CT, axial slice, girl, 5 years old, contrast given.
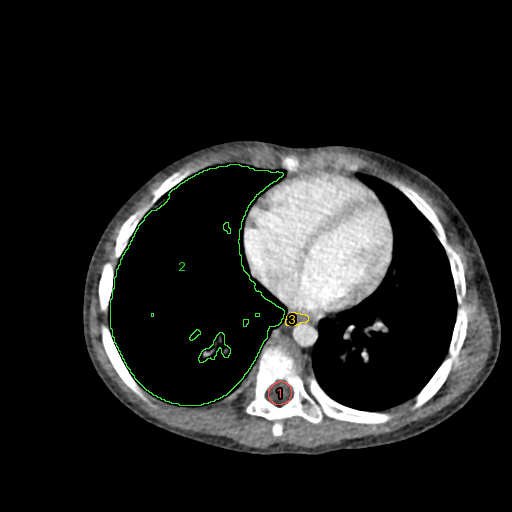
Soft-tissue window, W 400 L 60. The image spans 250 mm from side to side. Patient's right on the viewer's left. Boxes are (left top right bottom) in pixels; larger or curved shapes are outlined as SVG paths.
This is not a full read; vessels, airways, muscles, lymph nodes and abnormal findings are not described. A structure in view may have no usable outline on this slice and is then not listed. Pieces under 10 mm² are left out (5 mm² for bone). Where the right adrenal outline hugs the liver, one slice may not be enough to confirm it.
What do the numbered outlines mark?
1: spinal canal
2: right lung
3: esophagus
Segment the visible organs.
Right lung at outline M229 164L283 173L257 194L248 206L238 242L241 264L255 283V289L282 308L284 314L278 325L269 327L267 338L250 368L226 395L201 405H179L146 390L126 366L110 328L114 277L138 225L151 210L167 200L172 189L203 170Z with a hole M220 332L224 335V344L230 349L228 356L225 357L219 347L213 359L210 357L200 362L201 352L213 344Z. Heart: outline M314 173L339 174L364 185L379 200L392 235L389 263L378 285L361 301L331 313L303 311L283 302L255 277L244 250V227L254 203L274 186L296 176Z. Spinal canal at (268 381 291 404). Esophagus at (285 312 308 325). The left lung is at outline M366 179L385 183L412 204L443 249L455 291L451 337L437 368L418 391L399 403L379 409H359L335 399L320 384L312 361L322 320H330L340 329L341 339L349 344L337 355L339 366L346 365L356 354L363 364L369 366L370 349L375 347L373 334L391 336L390 326L380 315L365 325H343L338 320L341 314L367 300L398 272L395 262L400 249L399 226L392 208Z; (353 334 369 347). The bones are at (99 264 113 309); outline M104 328H106L109 332L117 353L133 380L139 393L133 390L120 377L110 361L103 344Z; (116 215 137 256); outline M177 172H186L187 174L154 200V192L166 180Z; outline M270 349L273 351L277 349L292 361L291 369L293 374L301 380L305 393L319 409L321 418L318 422L310 421L301 415L268 419L261 415L249 413L246 410L256 398L255 391L260 363L264 353Z with a hole M283 377L293 387L294 396L284 406L277 408L268 402L263 397V394L271 383L277 378Z; (273 423 281 435); (285 158 297 169); outline M312 380L315 381L319 388L330 399L338 404L354 410L382 414L387 416V419L379 423H361L341 420L329 416L324 411L320 402L311 390Z; outline M402 187L414 192L430 207L442 228L443 234L438 231V228L435 224L417 207L402 190Z; outline M461 309H463L466 312L467 318L465 337L463 339V342L455 359L451 362L450 369L443 383L434 394L423 403L417 406L416 404L418 402V396L422 390L443 363L452 357L450 347L454 327L458 319L459 311Z; (451 251 465 295). Skin surface at outline M236 140L292 146L342 144L374 150L420 171L449 196L479 246L500 321V345L493 368L474 395L455 413L426 431L384 445L316 454H255L216 447L158 427L129 409L107 387L92 363L84 336L86 277L104 230L125 200L153 172L195 150Z.